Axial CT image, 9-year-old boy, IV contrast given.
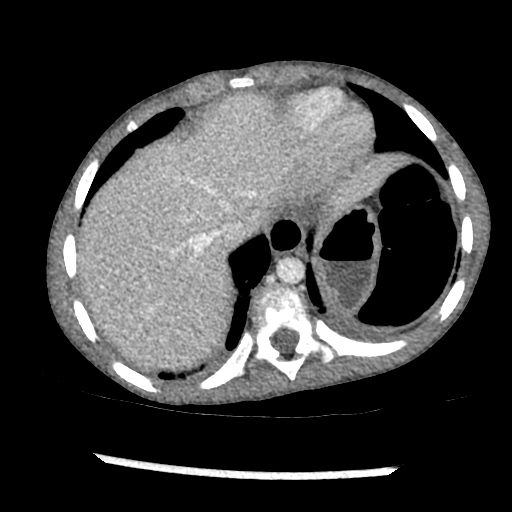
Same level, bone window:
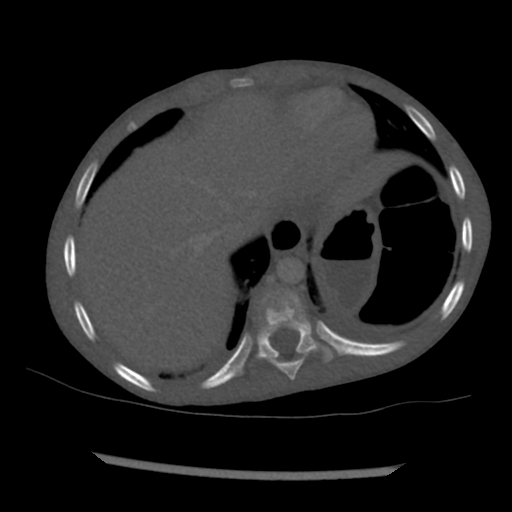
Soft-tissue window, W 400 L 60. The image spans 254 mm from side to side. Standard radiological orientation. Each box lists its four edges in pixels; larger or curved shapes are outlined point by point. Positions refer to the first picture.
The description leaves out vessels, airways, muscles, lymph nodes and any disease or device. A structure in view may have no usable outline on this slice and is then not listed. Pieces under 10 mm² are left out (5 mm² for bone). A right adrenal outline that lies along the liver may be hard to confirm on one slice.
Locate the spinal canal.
At left=271, top=328, right=298, bottom=352.
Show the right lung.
Outline (169, 108) (181, 109) (184, 115) (170, 131) (142, 147) (137, 147) (89, 198) (89, 190) (94, 181) (94, 177) (113, 148) (153, 116); outline (261, 234) (266, 238) (269, 247) (271, 255) (269, 266) (257, 284) (249, 290) (249, 304) (247, 306) (243, 330) (237, 344) (233, 348) (228, 348) (226, 346) (226, 339) (230, 331) (234, 315) (234, 305) (239, 293) (228, 259) (237, 248).
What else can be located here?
- Liver: outline (246, 90) (263, 92) (272, 99) (276, 120) (287, 144) (301, 166) (316, 180) (342, 180) (370, 154) (403, 154) (415, 159) (391, 172) (366, 195) (346, 204) (316, 228) (308, 226) (295, 215) (283, 213) (233, 247) (226, 255) (230, 292) (228, 315) (215, 350) (202, 362) (185, 369) (139, 367) (108, 341) (90, 315) (78, 263) (82, 221) (97, 192) (136, 152) (170, 134) (198, 106)
- Esophagus: left=268, top=216, right=303, bottom=256
- Heart: outline (305, 80) (341, 82) (361, 99) (371, 115) (373, 143) (360, 163) (342, 177) (323, 179) (312, 174) (300, 161) (280, 122) (276, 108) (277, 93) (285, 86)
- Left lung: left=306, top=267, right=321, bottom=305; left=307, top=235, right=312, bottom=249; outline (349, 84) (372, 90) (398, 106) (435, 147) (443, 162) (446, 176) (443, 177) (429, 163) (407, 151) (399, 149) (394, 151) (376, 150) (374, 115) (367, 103) (350, 88)
- Stomach: outline (359, 202) (365, 202) (375, 217) (377, 257) (367, 295) (355, 310) (345, 312) (324, 297) (314, 273) (312, 256) (326, 225) (341, 211)
- Large intestine: outline (420, 160) (439, 174) (454, 207) (458, 226) (455, 269) (436, 306) (417, 323) (396, 331) (372, 329) (359, 323) (356, 313) (372, 291) (380, 255) (375, 198) (394, 172)
- Skeleton: left=63, top=235, right=76, bottom=276; outline (76, 301) (81, 303) (93, 326) (96, 336) (93, 340) (91, 340) (85, 334) (78, 322) (74, 311) (74, 303); outline (94, 161) (97, 163) (97, 168) (83, 202) (79, 207) (76, 207) (75, 198) (78, 183) (88, 166); outline (116, 362) (119, 362) (144, 376) (149, 380) (155, 390) (147, 391) (125, 380) (114, 369) (113, 366); left=128, top=122, right=136, bottom=130; outline (245, 334) (248, 334) (251, 337) (252, 343) (251, 348) (243, 364) (242, 372) (215, 387) (202, 387) (201, 384) (210, 376) (213, 375) (230, 358) (237, 349); left=231, top=78, right=252, bottom=87; outline (277, 288) (288, 290) (297, 295) (302, 312) (311, 325) (312, 338) (328, 347) (332, 353) (332, 357) (326, 361) (321, 349) (310, 351) (304, 357) (293, 379) (266, 359) (257, 357) (256, 338) (259, 329) (256, 307) (266, 292) with a hole (281, 325) (295, 329) (300, 335) (296, 346) (297, 354) (291, 361) (283, 360) (269, 342) (270, 335); outline (319, 320) (332, 331) (351, 340) (368, 343) (387, 343) (403, 341) (404, 344) (400, 348) (384, 355) (340, 355) (316, 332) (316, 324); outline (406, 105) (415, 108) (431, 124) (435, 132) (434, 139) (429, 138) (418, 127) (408, 114) (405, 108); outline (460, 280) (463, 281) (464, 285) (462, 294) (452, 311) (448, 316) (442, 319) (440, 313) (442, 304) (452, 287) (455, 283); left=449, top=165, right=465, bottom=199; left=461, top=217, right=472, bottom=251
- Outer skin contour: outline (283, 60) (329, 62) (366, 72) (418, 103) (453, 138) (479, 178) (489, 210) (487, 250) (471, 295) (457, 319) (435, 343) (410, 361) (383, 373) (270, 399) (228, 405) (170, 405) (140, 397) (118, 385) (84, 357) (66, 337) (54, 316) (47, 290) (46, 259) (58, 206) (96, 142) (134, 105) (199, 74)